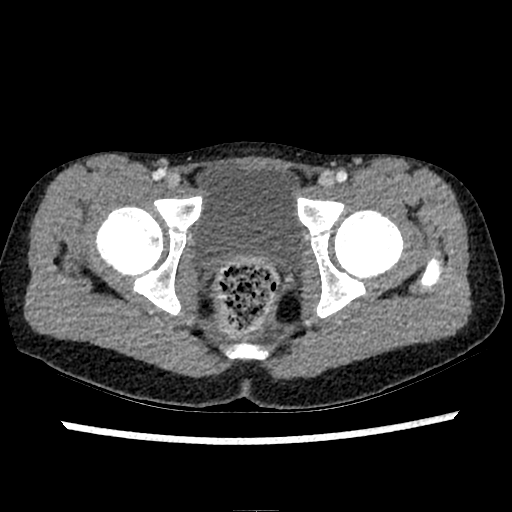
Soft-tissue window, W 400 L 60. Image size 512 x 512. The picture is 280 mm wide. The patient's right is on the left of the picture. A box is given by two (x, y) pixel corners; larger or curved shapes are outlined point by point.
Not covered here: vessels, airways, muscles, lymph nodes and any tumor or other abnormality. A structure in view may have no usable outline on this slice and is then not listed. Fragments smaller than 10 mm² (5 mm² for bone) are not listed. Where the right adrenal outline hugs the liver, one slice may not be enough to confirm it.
CT, axial slice, 10-year-old female, with intravenous contrast.
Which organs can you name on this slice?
Urinary bladder, rectum, right femoral head and left femoral head.
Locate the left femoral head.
Outline (358, 210) (373, 210) (386, 216) (398, 228) (403, 241) (401, 253) (394, 265) (373, 277) (361, 277) (349, 272) (338, 261) (334, 250) (334, 237) (338, 228) (348, 216); outline (432, 257) (438, 259) (441, 262) (442, 273) (437, 283) (433, 285) (426, 285) (421, 283) (420, 279) (424, 273) (428, 261); 12.4 cm².
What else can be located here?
- Urinary bladder: outline (214, 164) (274, 166) (294, 174) (298, 187) (296, 212) (308, 234) (301, 270) (295, 273) (281, 271) (269, 257) (252, 250) (239, 251) (207, 268) (195, 263) (191, 237) (203, 207) (199, 178) (205, 168); 29.9 cm²
- Rectum: outline (239, 258) (255, 258) (268, 262) (275, 268) (281, 286) (275, 304) (262, 326) (249, 335) (233, 338) (219, 328) (214, 281) (225, 264); 12.7 cm²
- Right femoral head: outline (124, 207) (144, 210) (157, 223) (162, 234) (162, 249) (159, 257) (151, 267) (138, 274) (126, 274) (115, 270) (102, 259) (96, 247) (95, 237) (103, 221) (112, 210); 10.7 cm²
- Other bones: outline (196, 196) (201, 197) (199, 216) (185, 231) (186, 241) (175, 269) (174, 291) (180, 309) (174, 315) (158, 307) (143, 294) (134, 291) (133, 287) (137, 278) (145, 275) (150, 268) (156, 270) (166, 260) (169, 253) (168, 231) (170, 228) (154, 202) (159, 199) (184, 199); outline (240, 344) (256, 346) (259, 350) (267, 352) (267, 354) (262, 359) (229, 357) (226, 353) (229, 350) (233, 351) (235, 346); outline (299, 197) (343, 204) (343, 210) (329, 229) (328, 257) (338, 271) (362, 282) (365, 289) (365, 293) (325, 317) (320, 317) (316, 311) (321, 296) (321, 277) (311, 246) (312, 236) (297, 214)
- Skin surface: outline (229, 142) (270, 142) (324, 154) (395, 154) (423, 160) (452, 174) (479, 206) (499, 263) (504, 304) (492, 332) (467, 353) (375, 397) (340, 407) (301, 412) (278, 411) (244, 401) (212, 407) (179, 407) (124, 399) (74, 381) (26, 354) (14, 337) (1, 298) (0, 255) (1, 245) (16, 213) (34, 184) (66, 162) (99, 152) (173, 153)